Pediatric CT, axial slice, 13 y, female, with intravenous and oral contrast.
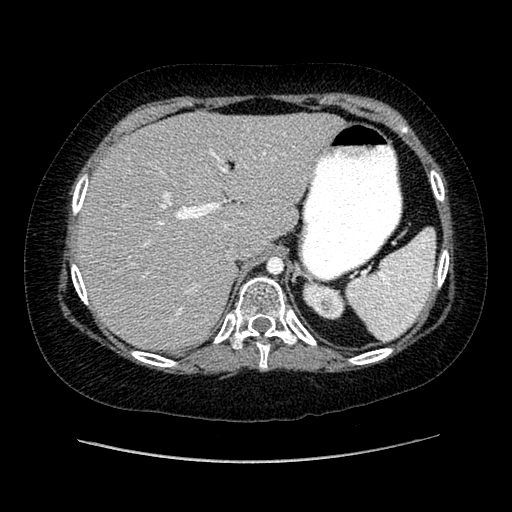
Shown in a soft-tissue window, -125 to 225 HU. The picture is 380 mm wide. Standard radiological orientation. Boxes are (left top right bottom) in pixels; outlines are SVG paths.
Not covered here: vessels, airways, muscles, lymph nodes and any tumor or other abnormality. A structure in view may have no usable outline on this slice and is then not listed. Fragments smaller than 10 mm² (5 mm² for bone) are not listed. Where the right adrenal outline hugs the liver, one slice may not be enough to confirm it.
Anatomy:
[{"structure": "vertebral canal", "location": ["outline M259 317H264L270 321L271 326L267 330L259 331L253 327V321Z"]},
{"structure": "liver", "location": ["outline M188 112L220 115L319 112L335 114L343 121L315 156L298 200V214L293 227L236 263L235 279L223 311L211 331L187 347L149 350L125 341L97 314L79 266L78 224L91 180L110 149L140 128Z"]},
{"structure": "spleen", "location": ["outline M426 226L433 227L435 231L429 293L417 317L402 333L391 340H381L370 331L349 303L345 294L346 285L354 278L376 271L385 257L406 245Z"]},
{"structure": "stomach", "location": ["outline M350 123L374 128L390 142L397 163L401 212L397 224L372 257L336 277L322 280L308 272L300 258L303 207L322 151L335 134Z"]},
{"structure": "left adrenal", "location": ["(292 260 312 283)"]},
{"structure": "left kidney", "location": ["outline M310 283L328 287L339 293L343 300V309L339 316L334 318L325 317L317 312L312 306L306 303L304 299V286Z"]},
{"structure": "bone", "location": ["outline M85 174L87 176L86 192L81 207L75 212L72 206L74 192L77 183Z", "outline M74 265L80 273L86 291L87 303H85L80 297L74 285L72 279V267Z", "outline M133 352H146L149 354H155L168 360H171L174 362V364L170 366H158L146 363L136 358L133 355Z", "outline M256 278L272 280L278 285L284 305L283 319H286V314L291 310L315 341L314 345L300 338L287 321L285 325L290 335L295 338L292 343H288L276 335L267 336L265 333L272 323L267 317L260 315L251 323V327L258 335H248L242 338L240 349L234 348L227 337L215 342L226 316L232 314L237 320L235 311L243 287Z", "(258 344 269 367)", "outline M386 348L390 349L391 351L381 359L361 364L354 363L350 360L367 352Z", "(403 127 408 133)", "outline M433 171L439 175L442 182L444 190V195L442 199L436 197L432 187L431 173Z", "outline M444 251L446 252L448 257L447 271L443 281L440 285H438V268L440 259Z"]},
{"structure": "body surface (skin)", "location": ["outline M308 62L365 66L397 79L429 107L463 158L479 199L487 249L483 306L463 350L444 371L419 387L358 407L288 421L242 423L180 417L148 410L128 411L104 405L74 390L52 370L38 346L30 324L24 287V246L30 211L42 178L66 138L109 90L152 68L172 64L299 65Z"]}]